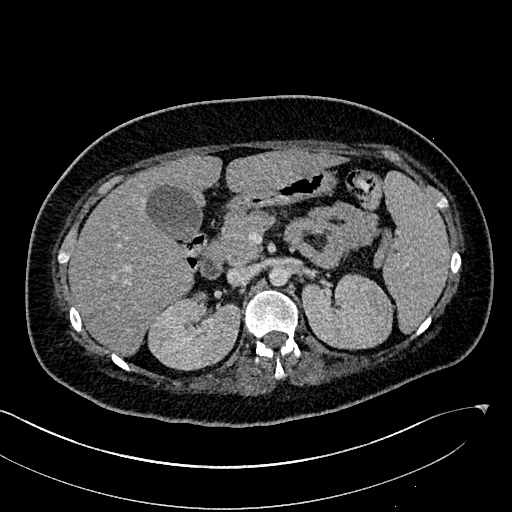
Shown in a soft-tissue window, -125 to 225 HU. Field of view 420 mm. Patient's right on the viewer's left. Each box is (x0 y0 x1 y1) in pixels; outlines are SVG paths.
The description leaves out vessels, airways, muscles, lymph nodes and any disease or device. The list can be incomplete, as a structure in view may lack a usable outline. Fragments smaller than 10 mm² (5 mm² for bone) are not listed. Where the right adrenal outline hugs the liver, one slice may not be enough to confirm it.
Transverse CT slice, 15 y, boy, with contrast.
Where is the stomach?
Outline M318 170H326L337 180L336 186L325 195L309 196L297 201L276 205L234 210H229L226 207L227 201L238 193L270 190Z.
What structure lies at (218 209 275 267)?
Pancreas.
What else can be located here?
Liver: outline M195 155L215 156L222 164L215 181L202 193L204 205L186 188L172 182L153 186L142 203L143 214L150 224L180 248L193 282L183 297L152 319L138 349L131 356L123 357L97 342L84 325L69 286L70 256L89 216L117 185L144 169Z; outline M281 149L306 150L349 158L346 161L316 169L268 189L236 192L228 187L226 170L232 160Z
Gallbladder: (144 183 203 239)
Right kidney: outline M199 291L207 293L205 317L224 304L238 306L237 335L229 352L220 360L194 370L173 369L150 351L148 332L161 312Z
Large intestine: outline M198 232H203L207 236V243L201 254L198 269L193 272L188 267L180 244L183 241L193 237Z; (344 167 382 211); outline M384 226L388 227L391 230L393 234V243L383 261L382 266L376 269L373 264V256L380 242V232Z
Duodenum: (199 239 223 279)
Spinal canal: (263 330 285 347)
Small intestine: outline M337 200H343L367 212H375L380 220V228L379 234L370 244L349 251L333 269L326 270L285 241L284 230L292 219L306 214L314 206L328 205Z
Left kidney: outline M347 274L372 280L391 303V331L376 346L335 347L321 340L310 326L302 304V287L306 284L319 286L333 306L335 288L339 280Z
Spleen: outline M390 170L411 179L431 201L444 223L449 244V271L443 289L420 323L408 334L398 325L397 305L383 278L384 262L395 245L397 234L382 188L383 179Z
Bones: (58 252 68 262); (70 308 81 330); (112 354 128 369); outline M267 291L282 294L295 306L297 311V323L293 332V340L299 351L297 355L294 353L293 349L283 354L281 352V349L286 344V340L289 337L284 331L270 329L258 337L249 330L246 324L245 318L248 305L259 293Z; (256 342 272 357); (276 362 283 376); (417 318 430 333); (451 253 460 271)
Skin surface: outline M286 94L338 98L383 112L430 140L459 170L479 203L493 255L491 307L475 346L453 365L344 409L252 427H211L128 415L102 407L51 377L38 361L30 342L24 289L28 247L36 217L64 171L99 137L139 116L192 102Z